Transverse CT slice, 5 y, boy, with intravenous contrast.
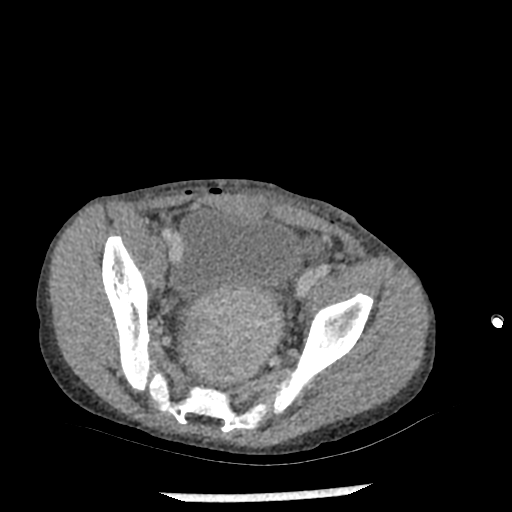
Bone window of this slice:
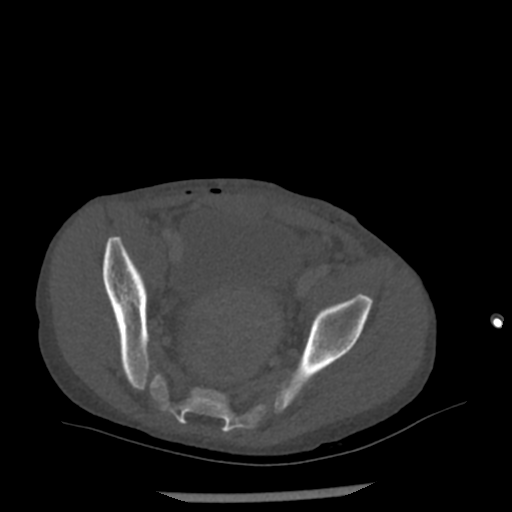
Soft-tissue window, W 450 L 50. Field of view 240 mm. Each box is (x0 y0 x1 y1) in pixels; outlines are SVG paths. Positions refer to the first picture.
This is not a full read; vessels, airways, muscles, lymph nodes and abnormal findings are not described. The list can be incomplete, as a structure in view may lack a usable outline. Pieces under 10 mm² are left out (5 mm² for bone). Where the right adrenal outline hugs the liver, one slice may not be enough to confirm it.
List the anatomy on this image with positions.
Bladder at outline M199 209L214 210L241 220H268L288 228L296 235L301 248L297 268L284 281L274 285L220 280L187 291L176 290L172 286L171 275L184 251L180 223L186 215Z. The rectum is at outline M189 318L194 319L198 323L204 335L219 355L242 373V376L237 381L221 385L206 383L193 375L184 365L177 350L176 339L180 323Z. Large bowel: outline M230 283L250 284L267 290L278 299L283 312V330L277 345L262 367L249 377H245L244 372L215 347L194 317L184 314L195 297L214 286Z. The small bowel is at (302 233 328 261). Bone: outline M110 236L121 238L141 274L147 293L149 368L143 389L133 387L123 371L118 330L104 289L102 262L105 243Z; outline M155 373L159 374L164 380L167 399L171 403H184L191 396V391L194 388H200L214 390L223 394L227 401V406L232 412L243 415L249 413L260 404L265 406V411L253 427H235L227 432L221 429L225 424L222 418L195 411L186 412L184 414L186 422L183 424L180 423L168 410H162L160 408L161 404L152 396L150 383Z; outline M358 293L369 296L372 304L356 342L345 354L313 375L291 402L281 411L276 412L274 410L276 395L298 366L316 314Z. The body surface (skin) is at outline M200 180L265 182L330 204L355 219L413 270L431 303L435 347L431 368L423 385L404 406L372 426L319 447L290 455L254 457L159 439L86 410L62 390L42 354L37 310L38 281L54 237L73 214L97 198L160 184Z.